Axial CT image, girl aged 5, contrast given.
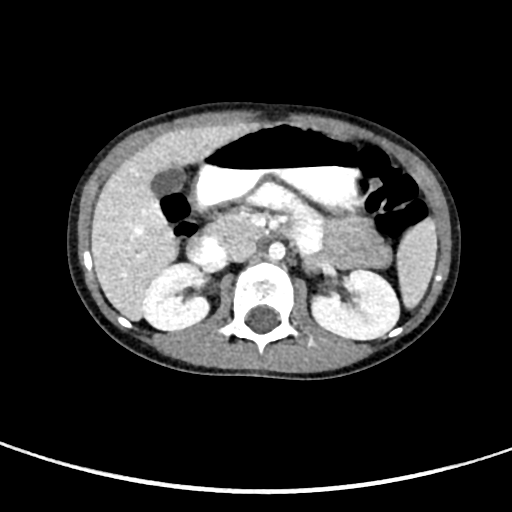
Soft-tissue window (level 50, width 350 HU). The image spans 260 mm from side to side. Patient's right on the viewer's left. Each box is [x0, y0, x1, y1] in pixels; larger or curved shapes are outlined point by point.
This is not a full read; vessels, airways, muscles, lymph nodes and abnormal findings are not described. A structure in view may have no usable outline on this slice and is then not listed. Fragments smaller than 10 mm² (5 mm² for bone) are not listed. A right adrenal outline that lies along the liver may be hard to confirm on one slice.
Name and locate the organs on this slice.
| Organ or tissue | Where |
|---|---|
| Liver | outline 242,123 261,125 227,139 194,163 163,165 149,176 148,189 157,199 157,207 177,244 178,253 143,291 140,318 130,320 106,297 94,269 92,221 102,188 126,160 163,134 199,126 |
| Right kidney | outline 175,264 189,264 196,267 203,280 200,285 188,285 176,291 174,295 179,296 182,303 192,297 203,297 208,301 209,309 198,322 192,325 176,330 162,330 153,326 146,319 143,312 143,298 156,276 |
| Gallbladder | [149, 166, 185, 194] |
| Large intestine | [159, 192, 199, 240]; outline 365,144 385,149 391,160 416,180 419,194 429,208 426,217 395,239 388,239 379,234 373,218 362,207 358,184 363,175 357,163 357,156 359,149 |
| Duodenum | [186, 235, 229, 272] |
| Stomach | outline 279,123 296,124 356,143 355,164 361,176 356,185 359,206 350,211 333,210 280,179 265,175 237,199 208,209 196,209 191,200 191,185 203,158 242,134 |
| Pancreas | outline 225,214 240,215 256,226 264,227 266,229 264,235 258,238 244,237 225,247 215,237 209,233 202,231 203,228 214,219 |
| Small intestine | outline 265,182 281,186 322,214 367,217 372,228 391,247 390,263 382,268 341,270 324,265 316,271 305,269 297,248 282,233 283,225 290,220 289,216 280,210 244,202 |
| Spinal canal | [247, 307, 277, 333] |
| Left kidney | outline 355,270 366,270 379,275 392,288 397,298 398,318 387,332 378,337 370,339 345,337 322,327 312,315 311,301 315,296 325,296 344,303 350,303 352,298 357,296 348,280 349,274 |
| Spleen | outline 427,218 431,219 435,228 435,262 429,283 422,297 413,308 407,310 402,300 398,282 397,251 405,235 |
| Bones | [84, 252, 91, 269]; [118, 317, 130, 327]; outline 264,262 283,270 289,279 293,304 287,322 296,333 289,333 282,338 269,341 260,351 257,343 252,339 239,337 232,332 225,335 219,330 224,325 230,324 235,317 234,296 238,278 248,268 with a hole 259,303 265,303 276,309 282,320 277,327 266,334 254,333 243,322 246,312; [389, 328, 401, 336] |
| Skin surface | outline 227,100 308,104 356,114 407,139 438,170 453,198 459,219 459,267 447,305 434,323 410,345 371,367 326,379 205,375 166,367 137,355 115,341 91,316 74,286 67,255 70,204 85,168 107,142 137,122 184,106 |